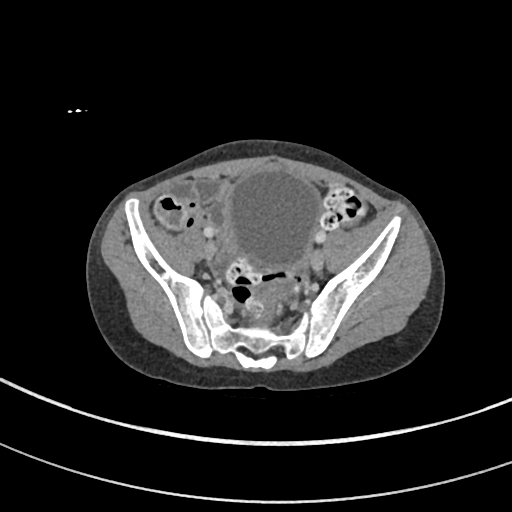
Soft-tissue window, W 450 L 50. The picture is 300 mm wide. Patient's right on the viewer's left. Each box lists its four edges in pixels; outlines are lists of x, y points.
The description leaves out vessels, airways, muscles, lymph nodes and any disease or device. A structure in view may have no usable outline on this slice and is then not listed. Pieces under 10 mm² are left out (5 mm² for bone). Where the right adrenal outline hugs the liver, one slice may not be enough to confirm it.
Pediatric CT, axial slice, girl, 9 years old, contrast given.
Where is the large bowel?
At left=152, top=193, right=210, bottom=231; outline (239, 255) (243, 255) (256, 264) (266, 268) (300, 272) (304, 279) (301, 283) (296, 281) (285, 281) (253, 286) (249, 283) (230, 284) (226, 281) (225, 272) (229, 265); left=319, top=186, right=369, bottom=231.
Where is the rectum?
Outline (290, 283) (299, 284) (301, 287) (299, 291) (292, 297) (278, 301) (274, 306) (272, 319) (260, 324) (255, 324) (245, 319) (240, 314) (229, 293) (230, 287) (238, 285) (247, 285) (255, 289) (262, 286) (276, 286).
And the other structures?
- Small bowel: outline (186, 179) (220, 179) (228, 183) (224, 210) (225, 226) (228, 236) (223, 236) (217, 231) (212, 220) (212, 212) (209, 209) (202, 207) (195, 198) (179, 199) (168, 189) (172, 184)
- Bladder: outline (270, 167) (303, 177) (320, 197) (319, 216) (309, 252) (306, 259) (295, 267) (279, 268) (261, 263) (243, 253) (230, 235) (227, 206) (232, 186) (244, 174)
- Bone: outline (130, 199) (138, 201) (143, 228) (163, 260) (175, 272) (195, 280) (201, 286) (203, 291) (199, 304) (202, 309) (204, 299) (209, 296) (220, 309) (223, 320) (233, 330) (256, 328) (276, 336) (292, 334) (306, 314) (303, 349) (289, 359) (282, 342) (270, 345) (270, 340) (251, 338) (228, 330) (215, 339) (220, 348) (227, 349) (243, 342) (246, 345) (240, 344) (234, 348) (237, 352) (255, 361) (273, 356) (275, 363) (269, 368) (246, 368) (231, 350) (221, 353) (213, 348) (207, 357) (192, 352) (185, 344) (167, 294) (135, 252) (125, 211) (125, 204); outline (396, 216) (400, 219) (399, 229) (381, 269) (352, 302) (324, 350) (308, 357) (306, 346) (310, 337) (312, 303) (326, 284) (353, 263)
- Body surface (skin): outline (246, 139) (282, 140) (323, 150) (402, 195) (418, 211) (439, 250) (445, 290) (437, 329) (426, 347) (410, 363) (379, 379) (331, 389) (302, 392) (203, 390) (181, 387) (144, 375) (127, 365) (109, 347) (92, 314) (86, 285) (88, 246) (100, 216) (128, 186) (214, 146)